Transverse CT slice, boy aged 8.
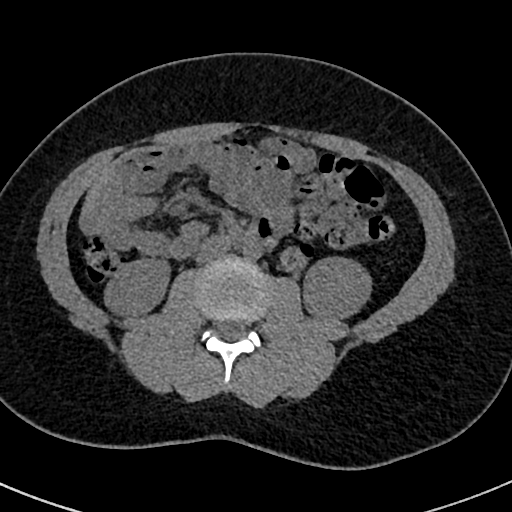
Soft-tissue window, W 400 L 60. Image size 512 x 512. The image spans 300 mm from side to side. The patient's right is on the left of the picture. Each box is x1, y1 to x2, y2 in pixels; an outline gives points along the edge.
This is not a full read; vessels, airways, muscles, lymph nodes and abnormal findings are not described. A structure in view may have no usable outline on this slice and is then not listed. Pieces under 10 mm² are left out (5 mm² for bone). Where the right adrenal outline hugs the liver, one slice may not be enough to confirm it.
Structures:
Small intestine at outline [241, 135, 279, 135, 321, 153, 357, 160, 384, 180, 386, 204, 358, 217, 332, 223, 321, 231, 309, 220, 299, 219, 289, 233, 270, 249, 249, 244, 214, 255, 208, 247, 201, 246, 188, 260, 118, 249, 101, 233, 85, 234, 81, 230, 80, 218, 94, 206, 102, 187, 113, 176, 122, 154, 127, 150] with a hole [310, 170, 321, 175, 318, 192, 311, 200, 300, 200, 294, 195, 293, 186]. Liver: outline [117, 159, 119, 159, 119, 161, 112, 174, 101, 185, 90, 208, 81, 215, 80, 214, 84, 198, 93, 179, 105, 166]. Large intestine: outline [91, 235, 101, 236, 113, 250, 128, 254, 130, 256, 128, 261, 116, 268, 101, 283, 98, 284, 92, 283, 88, 279, 84, 270, 83, 256, 80, 249, 83, 239]; outline [302, 221, 309, 223, 316, 231, 314, 242, 316, 257, 308, 262, 305, 268, 300, 272, 287, 273, 278, 271, 275, 266, 276, 258, 284, 248, 298, 241, 291, 235, 291, 232, 294, 226]; outline [312, 172, 318, 175, 318, 183, 315, 192, 311, 197, 301, 198, 296, 194, 296, 186, 305, 176]; outline [371, 212, 385, 213, 392, 218, 395, 231, 390, 238, 382, 241, 352, 245, 344, 249, 335, 249, 323, 241, 322, 235, 332, 226, 356, 220]. Right kidney at outline [152, 258, 167, 260, 170, 265, 169, 281, 159, 303, 149, 312, 138, 316, 118, 316, 110, 312, 103, 301, 104, 290, 109, 279, 118, 270, 132, 262]. Spinal canal: outline [224, 319, 235, 319, 242, 322, 244, 324, 244, 334, 240, 338, 232, 341, 220, 339, 214, 331, 214, 326, 218, 321]. Left kidney at outline [332, 256, 342, 256, 358, 262, 367, 270, 371, 279, 371, 291, 367, 300, 352, 315, 344, 319, 312, 315, 304, 303, 303, 282, 306, 274, 318, 260]. Bones at outline [251, 332, 254, 332, 257, 335, 259, 345, 255, 345, 250, 352, 240, 352, 233, 359, 231, 363, 229, 379, 226, 381, 226, 368, 224, 360, 218, 351, 209, 350, 207, 348, 207, 341, 211, 337, 215, 337, 224, 343, 233, 344, 243, 339, 248, 339, 248, 336]. Skin surface at outline [225, 52, 289, 54, 351, 70, 394, 92, 427, 115, 460, 149, 479, 176, 510, 233, 511, 372, 510, 379, 483, 414, 450, 441, 380, 467, 334, 470, 217, 439, 141, 449, 92, 447, 45, 433, 1, 405, 1, 185, 59, 123, 107, 88, 166, 62].